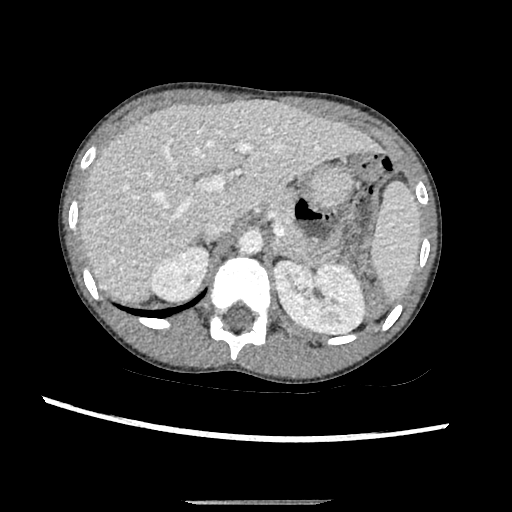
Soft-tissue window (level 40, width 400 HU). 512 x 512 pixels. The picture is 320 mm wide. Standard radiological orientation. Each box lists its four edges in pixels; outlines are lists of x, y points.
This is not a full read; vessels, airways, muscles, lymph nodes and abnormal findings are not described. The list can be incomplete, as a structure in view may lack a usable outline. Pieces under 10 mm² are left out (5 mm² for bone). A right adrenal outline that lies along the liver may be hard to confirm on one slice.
Pediatric CT, axial slice, male, 10 years old, with intravenous contrast.
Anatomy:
[{"structure": "liver", "location": ["outline (248, 99) (280, 102) (341, 122) (371, 138) (385, 152) (350, 153) (322, 161) (277, 188) (223, 234) (213, 238) (199, 237) (165, 254) (149, 273) (150, 295) (145, 299) (122, 302) (103, 293) (86, 257) (79, 222) (88, 174) (105, 146) (136, 120) (160, 108) (184, 103) (217, 104)"]},
{"structure": "right lung", "location": ["left=132, top=308, right=179, bottom=317"]},
{"structure": "right kidney", "location": ["outline (193, 245) (202, 246) (209, 253) (205, 275) (198, 289) (191, 297) (178, 303) (171, 303) (161, 299) (150, 286) (150, 273) (155, 265) (166, 256)"]},
{"structure": "spinal canal", "location": ["left=225, top=304, right=252, bottom=330"]},
{"structure": "pancreas", "location": ["outline (291, 185) (297, 191) (297, 197) (292, 207) (292, 219) (305, 238) (311, 261) (310, 265) (279, 253) (274, 249) (274, 242) (282, 238) (285, 234) (280, 219) (269, 202) (278, 191)"]},
{"structure": "left kidney", "location": ["outline (281, 260) (297, 262) (314, 273) (326, 263) (339, 263) (349, 267) (359, 282) (365, 301) (362, 321) (342, 335) (319, 333) (295, 323) (282, 307) (278, 296) (274, 266)"]},
{"structure": "small intestine", "location": ["outline (298, 182) (301, 184) (305, 196) (321, 210) (339, 208) (351, 200) (349, 217) (352, 233) (341, 262) (328, 261) (321, 263) (315, 269) (312, 267) (306, 236) (295, 222) (293, 215) (294, 205) (299, 196) (295, 186)"]},
{"structure": "stomach", "location": ["left=303, top=162, right=355, bottom=208"]},
{"structure": "large intestine", "location": ["outline (359, 153) (389, 154) (397, 166) (397, 171) (379, 189) (377, 218) (369, 247) (371, 262) (389, 307) (378, 318) (367, 323) (365, 322) (367, 301) (364, 290) (354, 270) (344, 261) (354, 231) (351, 214) (358, 184) (358, 177) (348, 161) (350, 156)"]},
{"structure": "spleen", "location": ["outline (394, 180) (403, 183) (413, 197) (419, 215) (420, 235) (411, 280) (396, 300) (388, 301) (372, 259) (371, 246) (384, 191)"]},
{"structure": "bones", "location": ["left=68, top=201, right=78, bottom=228", "left=80, top=147, right=95, bottom=168", "left=83, top=269, right=98, bottom=299", "left=139, top=318, right=169, bottom=329", "outline (238, 257) (256, 261) (265, 270) (269, 282) (269, 304) (266, 308) (264, 342) (259, 345) (245, 344) (233, 359) (229, 344) (211, 336) (210, 324) (214, 313) (212, 291) (216, 274) (228, 260) with a hole (237, 299) (243, 300) (260, 315) (250, 332) (234, 336) (222, 329) (221, 315)", "left=328, top=335, right=355, bottom=344", "left=382, top=305, right=401, bottom=329", "left=416, top=182, right=428, bottom=204", "left=419, top=239, right=430, bottom=266"]},
{"structure": "skin surface", "location": ["outline (174, 82) (211, 82) (260, 90) (295, 90) (342, 96) (381, 114) (412, 144) (437, 191) (441, 249) (433, 282) (421, 307) (401, 334) (383, 350) (344, 375) (313, 384) (277, 383) (235, 371) (178, 373) (156, 367) (133, 354) (91, 313) (72, 282) (60, 244) (58, 211) (68, 168) (82, 141) (110, 111) (142, 90)"]}]